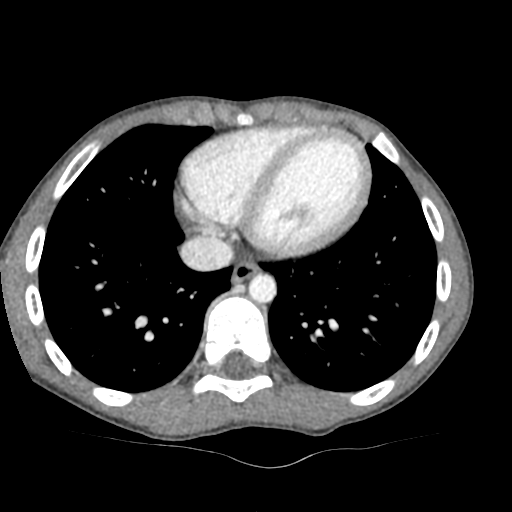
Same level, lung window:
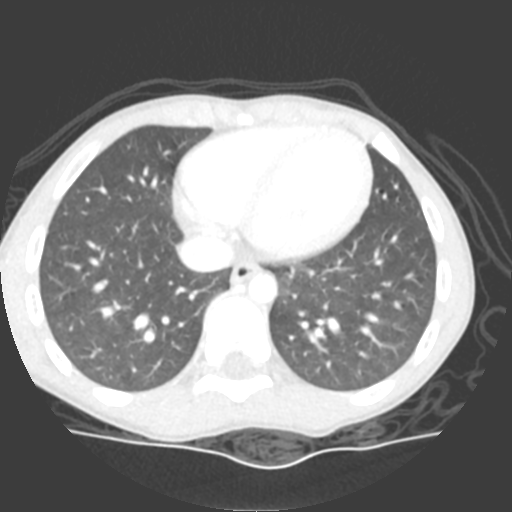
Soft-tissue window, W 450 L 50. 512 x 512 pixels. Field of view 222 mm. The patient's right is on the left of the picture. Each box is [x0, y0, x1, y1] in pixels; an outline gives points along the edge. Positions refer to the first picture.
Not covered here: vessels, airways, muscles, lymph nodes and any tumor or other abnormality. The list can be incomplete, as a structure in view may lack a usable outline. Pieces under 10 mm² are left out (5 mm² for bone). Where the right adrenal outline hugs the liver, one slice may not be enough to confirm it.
Transverse CT slice, boy aged 5, contrast-enhanced.
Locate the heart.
Outline 274,125 329,126 350,132 361,142 370,167 368,196 356,220 330,243 292,257 270,255 244,240 202,234 186,217 179,200 180,166 192,151 227,132.
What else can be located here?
- Right lung: outline 144,124 207,126 212,129 211,134 190,149 177,166 171,200 182,240 175,248 181,261 191,270 213,272 230,267 231,275 229,288 215,296 205,310 201,336 188,363 162,385 145,391 123,391 89,379 60,348 44,314 38,268 48,225 66,191 100,152 129,130 with a hole 142,314 148,317 148,323 137,330 133,321
- Vertebral canal: outline 234,350 240,350 243,352 247,357 250,366 248,374 240,379 234,379 229,377 223,370 226,358
- Esophagus: [232, 262, 259, 283]
- Left lung: outline 368,145 403,173 419,201 437,257 435,299 429,322 415,349 396,371 362,389 334,391 301,379 276,350 270,337 268,312 278,294 278,283 261,263 295,262 311,256 330,247 351,229 367,206 372,187 with a hole 329,317 333,317 340,326 336,332 327,325 with a hole 316,327 322,329 324,336 314,343 309,334
- Bone: outline 38,227 41,227 44,231 43,245 37,266 30,272 26,269 25,266 25,254 29,239 35,229; outline 30,285 33,285 37,289 43,311 43,317 37,325 34,324 29,318 25,303 25,292; [45, 339, 71, 375]; outline 92,143 98,147 95,154 69,186 58,197 55,197 54,191 56,185 65,169 77,154 86,146; [93, 388, 132, 406]; outline 208,374 231,380 248,380 259,375 266,375 271,380 272,384 269,387 259,389 251,393 243,401 234,401 217,390 209,389 198,393 194,391 194,386 196,383; outline 227,298 246,300 255,306 262,315 269,346 269,355 264,361 257,362 241,349 234,348 225,354 219,362 215,364 208,362 205,353 208,317 215,305; [238, 114, 252, 124]; outline 387,380 393,381 393,387 387,394 376,402 368,405 357,405 350,400 350,398 353,395; [373, 132, 398, 162]; outline 435,320 437,321 439,327 434,344 429,353 420,362 415,363 415,354 418,344 428,326; outline 425,197 430,200 435,206 442,220 443,237 440,241 434,237 424,214 422,199; [437, 261, 451, 301]
- Body surface (skin): outline 179,96 234,100 297,96 350,108 386,128 439,188 459,223 467,245 472,270 472,301 467,321 449,352 408,396 371,417 319,435 252,427 198,439 170,441 139,435 108,423 52,393 35,380 22,358 1,305 1,234 47,172 92,128 130,108